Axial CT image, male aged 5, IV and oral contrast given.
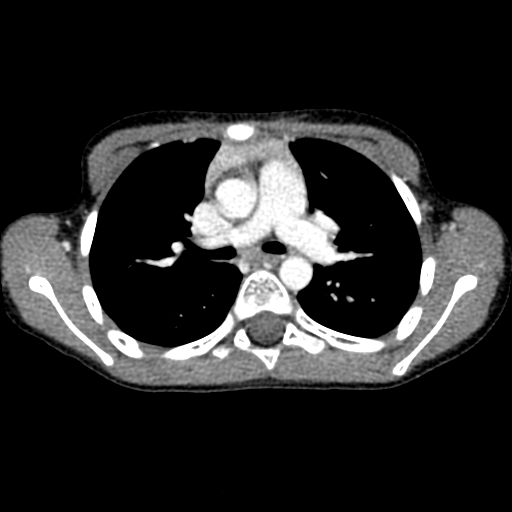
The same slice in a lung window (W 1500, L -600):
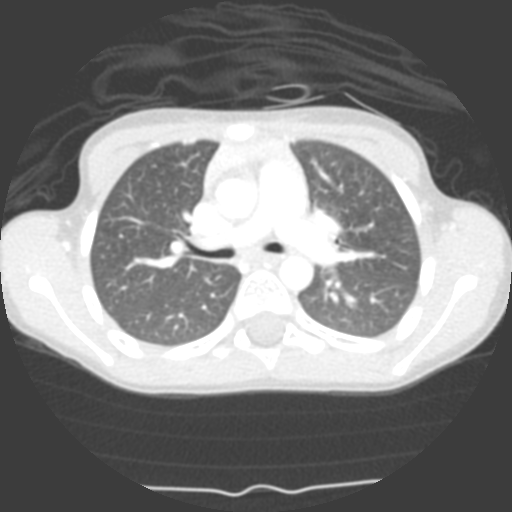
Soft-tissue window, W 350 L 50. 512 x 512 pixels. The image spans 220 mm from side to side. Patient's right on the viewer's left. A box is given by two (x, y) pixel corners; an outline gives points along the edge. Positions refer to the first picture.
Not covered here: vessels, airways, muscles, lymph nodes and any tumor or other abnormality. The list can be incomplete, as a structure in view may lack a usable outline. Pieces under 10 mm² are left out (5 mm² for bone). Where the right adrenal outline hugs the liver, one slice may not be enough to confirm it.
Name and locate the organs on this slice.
Right lung: outline (199, 140) (209, 140) (217, 145) (205, 169) (201, 197) (191, 211) (181, 215) (185, 225) (171, 242) (169, 253) (151, 263) (159, 268) (170, 267) (189, 255) (232, 266) (240, 275) (239, 283) (224, 317) (208, 333) (176, 344) (145, 341) (131, 335) (117, 323) (102, 305) (96, 291) (91, 250) (98, 218) (114, 185) (138, 158) (168, 144) (185, 145)
Thymus: outline (266, 137) (277, 137) (281, 139) (301, 170) (297, 171) (286, 162) (272, 156) (236, 165) (223, 172) (217, 178) (211, 189) (211, 197) (208, 199) (204, 191) (206, 174) (213, 157) (220, 147) (225, 143) (248, 144)
Spinal canal: (250, 314)-(281, 343)
Esophagus: (256, 253)-(279, 264)
Left lung: outline (301, 141) (330, 143) (368, 161) (391, 183) (412, 221) (420, 254) (416, 289) (399, 319) (381, 333) (359, 335) (326, 325) (313, 318) (299, 299) (300, 293) (320, 273) (328, 275) (325, 285) (331, 289) (329, 294) (335, 300) (341, 289) (336, 266) (361, 255) (342, 246) (342, 225) (332, 213) (311, 201) (304, 170) (294, 152) (294, 146)
Bones: outline (36, 275) (47, 280) (51, 286) (59, 305) (69, 320) (88, 339) (111, 358) (111, 364) (106, 364) (92, 348) (69, 328) (49, 298) (42, 293) (34, 291) (30, 288) (29, 280) (31, 277); (81, 212)-(96, 255); (82, 286)-(102, 323); (108, 330)-(142, 357); (150, 140)-(159, 147); outline (229, 315) (231, 316) (233, 322) (230, 329) (205, 352) (198, 355) (190, 356) (185, 359) (173, 359) (165, 355) (167, 352) (175, 348) (189, 344) (211, 334) (224, 323); (213, 349)-(227, 357); (230, 126)-(252, 139); (234, 329)-(249, 349); (235, 270)-(290, 318); (252, 349)-(278, 368); outline (290, 323) (300, 332) (318, 341) (322, 341) (323, 347) (318, 352) (312, 353) (300, 345) (285, 344) (283, 342) (283, 338) (286, 331) (286, 327); outline (299, 309) (307, 317) (321, 326) (349, 336) (375, 340) (381, 342) (383, 345) (379, 349) (369, 352) (349, 351) (332, 345) (323, 337) (306, 329) (297, 320) (296, 313); outline (394, 176) (402, 181) (413, 196) (420, 214) (420, 220) (418, 223) (412, 216) (398, 191) (393, 179); outline (465, 275) (472, 275) (476, 278) (475, 286) (465, 291) (456, 300) (439, 329) (412, 358) (404, 372) (401, 374) (394, 373) (393, 369) (396, 365) (407, 357) (418, 346) (438, 322) (451, 299) (456, 282); (397, 307)-(421, 339); (420, 257)-(434, 294)
Skin surface: outline (304, 108) (354, 110) (391, 122) (416, 144) (432, 180) (442, 192) (482, 209) (510, 233) (510, 301) (490, 330) (470, 349) (416, 379) (385, 389) (148, 392) (124, 387) (102, 377) (30, 335) (9, 316) (1, 303) (1, 228) (27, 214) (67, 205) (78, 190) (84, 150) (104, 127) (126, 116) (151, 110) (256, 112)